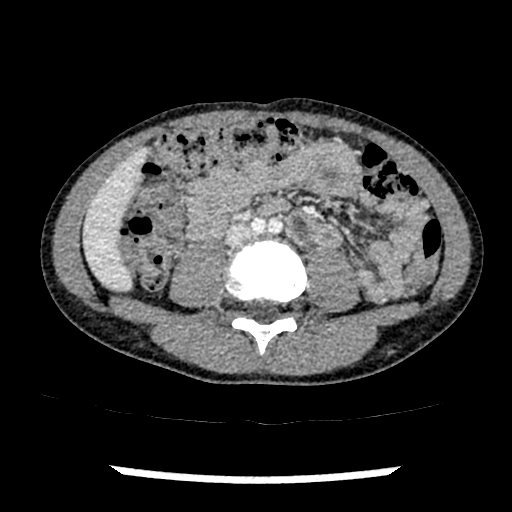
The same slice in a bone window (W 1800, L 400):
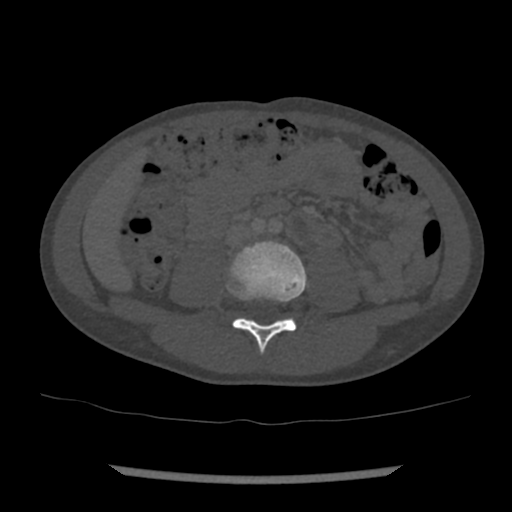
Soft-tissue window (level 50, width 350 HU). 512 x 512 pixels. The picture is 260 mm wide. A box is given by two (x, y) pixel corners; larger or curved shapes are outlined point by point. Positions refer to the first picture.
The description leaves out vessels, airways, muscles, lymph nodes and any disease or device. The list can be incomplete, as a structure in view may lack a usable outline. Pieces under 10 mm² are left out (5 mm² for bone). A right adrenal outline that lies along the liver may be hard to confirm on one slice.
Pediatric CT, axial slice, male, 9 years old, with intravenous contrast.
Anatomy:
Liver: outline (144, 147) (145, 155) (117, 230) (117, 249) (131, 278) (131, 288) (128, 291) (116, 291) (99, 281) (88, 264) (82, 241) (84, 220) (94, 196) (105, 180) (130, 155); 11.6 cm². Large intestine at outline (268, 115) (286, 118) (299, 127) (301, 137) (297, 147) (254, 151) (240, 156) (231, 165) (190, 178) (172, 178) (181, 210) (183, 242) (171, 255) (163, 286) (156, 291) (146, 290) (126, 267) (118, 240) (122, 217) (150, 146) (168, 130) (232, 124); (360, 140)-(421, 200); (404, 216)-(441, 288); 40.9 cm². Small intestine at outline (328, 142) (338, 142) (351, 149) (358, 165) (358, 187) (372, 200) (386, 202) (423, 197) (429, 202) (425, 211) (427, 216) (411, 255) (401, 269) (405, 289) (399, 297) (382, 303) (367, 299) (356, 273) (356, 258) (360, 258) (373, 272) (376, 282) (383, 281) (377, 264) (368, 256) (368, 248) (377, 240) (387, 240) (393, 227) (402, 220) (369, 208) (355, 198) (329, 197) (288, 185) (258, 195) (233, 212) (221, 238) (197, 241) (186, 238) (184, 193) (191, 180) (232, 167) (245, 156) (268, 151) (278, 151) (287, 156) (308, 144); (258, 197)-(290, 215); (285, 211)-(342, 249); 38.4 cm². Bones at outline (261, 242) (280, 244) (298, 256) (306, 274) (306, 286) (299, 295) (288, 301) (263, 296) (241, 299) (229, 291) (226, 286) (231, 278) (229, 269) (236, 255) (245, 246); outline (238, 317) (251, 319) (261, 325) (268, 325) (276, 320) (290, 317) (294, 320) (296, 328) (291, 332) (284, 330) (277, 333) (269, 340) (263, 353) (260, 353) (256, 339) (248, 331) (235, 328) (232, 325) (232, 322). Skin surface at outline (287, 98) (321, 100) (373, 116) (421, 144) (456, 180) (477, 218) (483, 256) (473, 295) (453, 323) (408, 358) (377, 373) (332, 384) (273, 385) (212, 383) (195, 379) (115, 351) (69, 321) (48, 290) (40, 249) (50, 207) (76, 168) (124, 130) (172, 108) (203, 102) (270, 102).